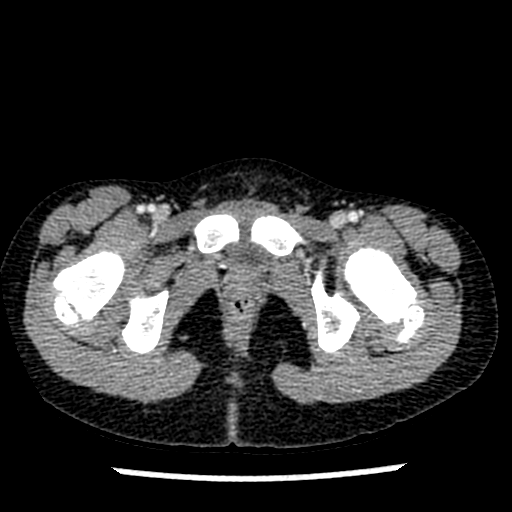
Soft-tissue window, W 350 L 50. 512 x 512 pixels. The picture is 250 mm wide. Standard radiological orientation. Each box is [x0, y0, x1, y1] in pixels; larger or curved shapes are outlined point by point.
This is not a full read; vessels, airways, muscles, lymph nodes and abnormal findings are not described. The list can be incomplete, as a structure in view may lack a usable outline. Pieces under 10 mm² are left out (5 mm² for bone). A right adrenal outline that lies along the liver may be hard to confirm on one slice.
Transverse CT slice, male aged 6, with intravenous and oral contrast.
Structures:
The rectum is at [228, 293, 257, 320]; 1.5 cm². The prostate is at [225, 265, 258, 290]; 1.7 cm². The right proximal femur is at outline 98,254 111,254 121,259 121,278 107,301 92,313 87,314 86,326 76,330 74,325 64,321 56,310 55,304 58,295 54,288 56,279 86,259; 8.0 cm². The left proximal femur is at outline 367,250 377,250 385,254 395,264 411,291 419,299 421,320 415,330 405,337 399,337 396,333 397,328 370,308 354,288 349,272 350,263 359,253; 9.0 cm². Other bones: [122, 291, 168, 353]; [195, 214, 238, 253]; [251, 216, 300, 255]; outline 318,276 328,296 332,297 338,293 355,308 359,315 348,340 334,352 325,351 318,343 317,315 311,294 311,288; [344, 252, 357, 280]. Skin surface: outline 237,158 276,160 340,188 393,196 428,206 459,223 483,254 497,302 495,343 476,380 443,403 387,429 338,443 293,449 196,448 146,443 86,425 50,404 24,363 1,300 1,253 26,216 49,194 76,182 98,179 167,180.